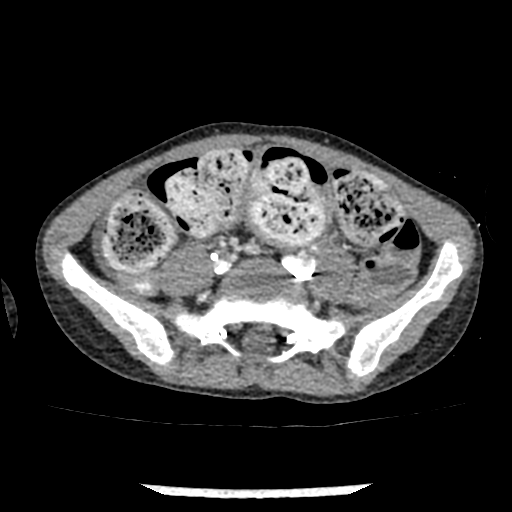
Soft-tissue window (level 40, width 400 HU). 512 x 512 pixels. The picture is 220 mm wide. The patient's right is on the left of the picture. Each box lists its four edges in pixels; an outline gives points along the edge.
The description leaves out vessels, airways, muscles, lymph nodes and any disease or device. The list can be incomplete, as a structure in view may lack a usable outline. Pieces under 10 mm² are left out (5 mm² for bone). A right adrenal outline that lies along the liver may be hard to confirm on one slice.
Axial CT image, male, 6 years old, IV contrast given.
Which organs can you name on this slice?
Small intestine and large intestine.
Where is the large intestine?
Outline (267, 144) (288, 146) (327, 164) (358, 168) (386, 182) (414, 219) (420, 233) (422, 249) (415, 279) (400, 292) (381, 301) (362, 306) (349, 304) (346, 296) (358, 276) (359, 262) (377, 254) (379, 249) (355, 244) (335, 218) (313, 241) (297, 248) (274, 247) (243, 224) (205, 238) (179, 234) (172, 250) (151, 268) (159, 274) (160, 288) (155, 296) (134, 293) (107, 275) (106, 270) (116, 270) (102, 249) (105, 217) (120, 195) (143, 184) (144, 177) (152, 168) (218, 148) (253, 148).
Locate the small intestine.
At left=92, top=211, right=108, bottom=268.
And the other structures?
- Skeleton: outline (67, 255) (100, 286) (149, 314) (162, 326) (172, 352) (166, 362) (159, 363) (149, 358) (139, 349) (135, 338) (128, 330) (117, 323) (99, 303) (66, 280) (62, 262); outline (221, 300) (231, 302) (244, 300) (255, 304) (280, 300) (291, 305) (301, 305) (315, 318) (340, 323) (343, 332) (327, 347) (315, 352) (298, 351) (279, 361) (276, 358) (290, 350) (298, 338) (288, 327) (268, 321) (236, 321) (222, 326) (219, 333) (221, 342) (204, 343) (178, 324) (179, 316) (201, 317); outline (447, 243) (455, 247) (461, 266) (460, 273) (447, 284) (437, 299) (423, 305) (412, 316) (397, 338) (382, 350) (373, 369) (363, 375) (355, 373) (349, 367) (348, 362) (357, 335) (368, 324) (401, 307) (426, 284) (442, 248)
- Outer skin contour: outline (219, 122) (300, 126) (328, 132) (356, 144) (444, 194) (471, 215) (483, 247) (479, 289) (463, 334) (440, 361) (408, 381) (354, 401) (308, 403) (287, 398) (232, 399) (129, 379) (85, 355) (66, 336) (44, 298) (36, 269) (36, 245) (48, 215) (67, 196) (103, 172) (179, 134)